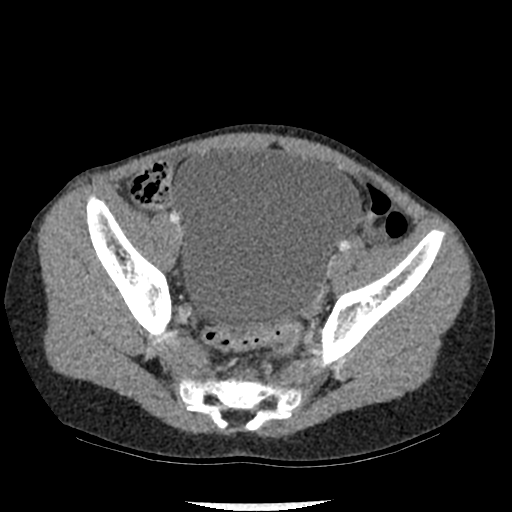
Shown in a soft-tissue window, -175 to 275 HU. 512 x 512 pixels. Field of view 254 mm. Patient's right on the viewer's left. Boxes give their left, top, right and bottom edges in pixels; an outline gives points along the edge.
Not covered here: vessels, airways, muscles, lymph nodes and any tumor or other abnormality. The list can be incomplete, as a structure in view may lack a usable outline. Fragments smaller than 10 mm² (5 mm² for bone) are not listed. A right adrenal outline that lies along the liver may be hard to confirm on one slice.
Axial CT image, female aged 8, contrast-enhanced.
On this slice:
| Structure | Location |
|---|---|
| Large intestine | left=126, top=158, right=173, bottom=211; outline (290, 321) (302, 322) (304, 334) (298, 349) (283, 358) (268, 357) (269, 351) (266, 348) (242, 353) (223, 353) (204, 345) (197, 337) (199, 329) (204, 324) (241, 330); left=363, top=182, right=408, bottom=246; 16.7 cm² |
| Urinary bladder | outline (229, 148) (278, 150) (311, 158) (342, 172) (357, 189) (361, 200) (360, 220) (333, 250) (319, 291) (302, 317) (247, 327) (221, 326) (205, 319) (190, 298) (183, 277) (183, 234) (173, 195) (174, 176) (179, 166) (192, 156); 64.8 cm² |
| Rectum | left=235, top=364, right=260, bottom=381 |
| Bones | outline (91, 197) (104, 203) (136, 251) (157, 268) (166, 280) (171, 305) (170, 318) (159, 335) (151, 334) (134, 317) (97, 256) (87, 223) (86, 207); outline (232, 380) (254, 382) (276, 391) (280, 390) (282, 394) (292, 390) (299, 393) (300, 400) (290, 411) (291, 414) (288, 417) (267, 419) (252, 430) (248, 429) (246, 425) (258, 412) (275, 412) (277, 410) (280, 399) (277, 394) (271, 393) (252, 407) (243, 408) (225, 405) (215, 393) (206, 390) (202, 396) (202, 403) (207, 406) (218, 407) (220, 418) (226, 422) (226, 425) (222, 428) (208, 413) (187, 409) (189, 405) (180, 394) (180, 385) (184, 381) (193, 382) (197, 387) (198, 384) (203, 386) (208, 382) (219, 383); outline (432, 230) (444, 233) (434, 260) (420, 282) (348, 352) (324, 365) (321, 353) (322, 330) (340, 296) (389, 273) |
| Skin surface | outline (241, 124) (295, 126) (348, 146) (438, 209) (464, 237) (491, 295) (494, 339) (487, 362) (469, 395) (439, 427) (393, 447) (334, 460) (187, 459) (145, 453) (83, 433) (65, 423) (42, 395) (22, 358) (3, 299) (14, 254) (35, 217) (70, 180) (86, 170) (187, 136) |